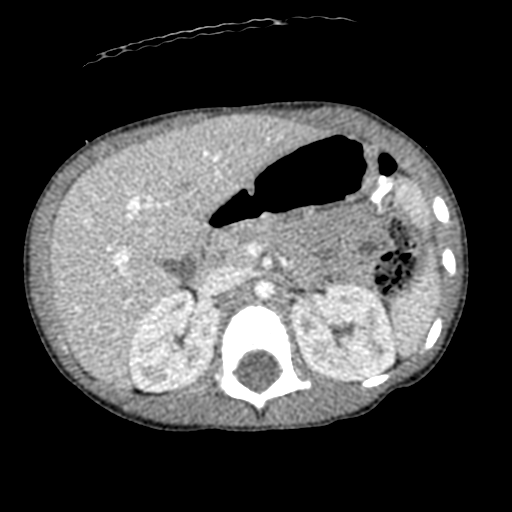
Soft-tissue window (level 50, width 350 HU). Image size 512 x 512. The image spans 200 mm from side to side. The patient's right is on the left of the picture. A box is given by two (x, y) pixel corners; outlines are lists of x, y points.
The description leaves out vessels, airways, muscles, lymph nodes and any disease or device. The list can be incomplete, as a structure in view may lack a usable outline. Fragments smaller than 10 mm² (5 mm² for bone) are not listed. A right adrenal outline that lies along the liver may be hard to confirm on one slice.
Pediatric CT, axial slice, male under 2 years old, with intravenous and oral contrast.
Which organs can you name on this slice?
Vertebral canal, liver, gallbladder, spleen, stomach, pancreas, duodenum, small bowel, large bowel, right kidney and left kidney.
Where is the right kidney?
Outline (185, 291) (191, 295) (192, 312) (181, 334) (174, 335) (172, 340) (178, 346) (183, 346) (191, 321) (217, 308) (211, 357) (200, 375) (190, 383) (167, 391) (141, 389) (134, 385) (128, 363) (134, 331) (140, 320) (160, 300).
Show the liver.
Outline (244, 114) (270, 116) (331, 132) (277, 155) (224, 196) (200, 223) (191, 248) (185, 249) (179, 258) (160, 256) (152, 260) (178, 285) (150, 302) (130, 326) (125, 372) (131, 389) (90, 376) (80, 365) (68, 341) (50, 277) (52, 228) (64, 194) (87, 169) (123, 148) (202, 120).
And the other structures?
- Vertebral canal: (235, 350)-(281, 392)
- Gallbladder: outline (186, 251) (191, 255) (195, 262) (195, 272) (193, 276) (187, 281) (182, 282) (176, 280) (160, 269) (154, 261) (160, 258) (179, 260) (182, 258) (184, 252)
- Spleen: outline (403, 182) (413, 182) (425, 204) (433, 231) (439, 282) (439, 304) (435, 316) (414, 351) (405, 357) (401, 357) (398, 350) (392, 309) (397, 302) (413, 296) (420, 290) (426, 272) (426, 248) (419, 229) (407, 216) (394, 195) (395, 189)
- Stomach: outline (337, 133) (356, 136) (375, 146) (374, 175) (367, 192) (334, 207) (269, 218) (254, 193) (252, 179) (294, 148)
- Pancreas: (218, 220)-(275, 257)
- Duodenum: outline (247, 183) (249, 183) (251, 192) (264, 215) (232, 223) (218, 229) (215, 233) (216, 255) (221, 263) (214, 269) (199, 272) (192, 249) (202, 224) (221, 202)
- Small bowel: outline (361, 200) (381, 221) (383, 241) (381, 247) (373, 248) (367, 256) (364, 267) (367, 285) (335, 282) (321, 291) (296, 289) (270, 248) (278, 229) (274, 220) (334, 210)
- Large bowel: outline (382, 149) (391, 152) (399, 162) (392, 195) (404, 216) (418, 231) (424, 250) (423, 267) (416, 287) (395, 301) (379, 296) (368, 280) (371, 255) (387, 245) (384, 220) (367, 203) (376, 178) (376, 156)
- Left kidney: outline (337, 285) (358, 286) (370, 291) (383, 308) (391, 331) (393, 362) (363, 379) (335, 379) (313, 370) (302, 355) (294, 330) (291, 305) (296, 303) (324, 321) (336, 346) (342, 348) (339, 340) (350, 336) (354, 329) (351, 321) (346, 323) (342, 320) (326, 295) (329, 287)
- Bone: outline (259, 305) (279, 317) (288, 337) (293, 370) (299, 380) (310, 383) (307, 388) (298, 388) (268, 398) (260, 407) (247, 400) (232, 397) (220, 385) (223, 375) (223, 336) (226, 329) (238, 312) (248, 306) with a hole (256, 348) (272, 353) (283, 370) (279, 378) (260, 394) (243, 386) (231, 373) (243, 354); (363, 374)-(387, 387); (425, 319)-(441, 348); (433, 197)-(448, 222); (442, 249)-(455, 273)
- Body surface (skin): outline (296, 100) (344, 103) (380, 116) (421, 146) (449, 182) (466, 231) (468, 282) (461, 316) (442, 356) (419, 380) (368, 411) (315, 427) (270, 431) (168, 431) (134, 423) (103, 408) (74, 386) (53, 363) (28, 308) (23, 279) (24, 239) (33, 208) (45, 185) (76, 150) (124, 124) (188, 108)